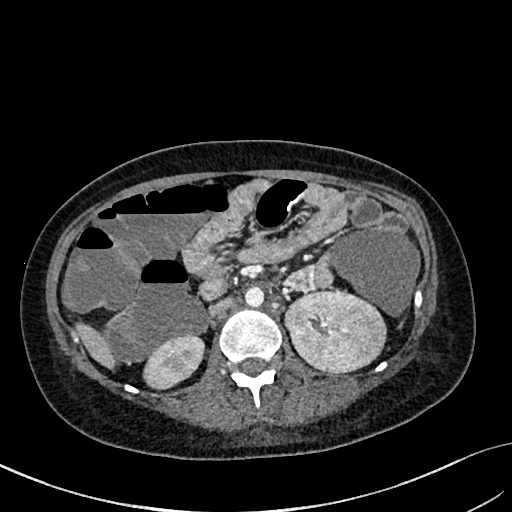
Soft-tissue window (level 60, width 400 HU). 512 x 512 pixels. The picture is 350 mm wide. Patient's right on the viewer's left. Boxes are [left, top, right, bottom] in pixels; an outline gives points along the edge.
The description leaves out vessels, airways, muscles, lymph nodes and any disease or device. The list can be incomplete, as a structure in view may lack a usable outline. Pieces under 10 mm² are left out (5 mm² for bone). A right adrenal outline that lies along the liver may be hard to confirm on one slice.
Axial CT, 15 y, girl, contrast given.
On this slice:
Large bowel: outline 210,182 222,182 227,186 229,208 212,214 176,257 188,274 187,290 196,294 207,309 210,317 207,330 202,335 188,334 169,339 141,362 116,365 100,333 100,328 115,314 102,306 80,314 61,302 64,272 78,236 100,210 125,196 172,184; outline 371,227 388,228 405,234 420,253 419,271 409,303 396,317 358,294 347,279 337,274 328,257 328,251 337,237. Liver at outline 77,322 80,322 93,328 99,334 113,357 114,365 112,368 108,369 102,365 88,352 83,345 76,330 75,325. Right kidney at [143, 336, 204, 388]. Small bowel at outline 259,178 295,179 338,191 361,192 379,202 385,211 402,213 408,229 404,232 384,225 356,226 350,222 348,214 341,228 289,259 245,264 235,258 237,250 257,238 277,241 295,235 318,208 299,202 292,207 287,219 274,228 261,227 250,212 240,227 223,238 215,249 215,257 230,272 227,289 215,299 204,300 198,291 200,283 186,268 183,250 205,223 229,207 232,192; outline 324,253 326,254 327,259 333,268 335,276 334,280 328,287 308,292 298,292 286,287 282,283 283,279 297,270 316,263. The vertebral canal is at [237, 357, 268, 376]. Left kidney: outline 330,290 346,292 365,301 378,312 385,325 385,341 376,356 350,371 329,371 310,364 294,346 285,323 286,311 296,300. Bone: [125, 385, 137, 392]; [220, 310, 281, 362]; outline 271,369 275,372 273,375 273,381 270,384 265,383 259,388 259,406 257,407 251,390 246,386 239,386 231,376 233,373 238,372 255,378 262,372; [376, 362, 386, 371]; [415, 292, 421, 305]. Body surface (skin) at outline 214,140 287,140 347,150 398,170 432,196 449,220 461,246 475,307 475,341 471,358 462,378 448,395 402,425 343,447 318,453 224,461 177,459 113,447 81,433 57,414 34,378 20,324 22,282 38,236 69,198 109,170 163,148.